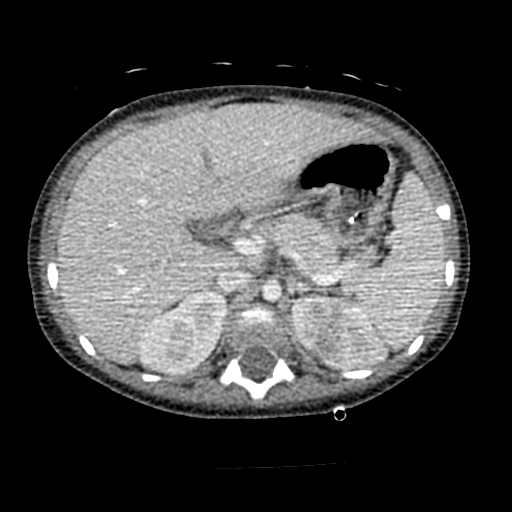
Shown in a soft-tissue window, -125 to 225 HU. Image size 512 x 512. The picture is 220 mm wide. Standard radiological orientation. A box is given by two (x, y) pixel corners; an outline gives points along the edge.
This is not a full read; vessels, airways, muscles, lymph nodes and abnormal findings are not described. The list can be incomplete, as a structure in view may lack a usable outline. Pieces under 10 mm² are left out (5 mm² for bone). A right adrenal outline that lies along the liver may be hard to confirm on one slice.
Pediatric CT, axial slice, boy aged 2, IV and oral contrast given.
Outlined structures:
Liver: outline (235, 103) (306, 106) (369, 126) (394, 143) (355, 140) (331, 145) (310, 155) (297, 167) (274, 207) (251, 212) (232, 207) (205, 219) (187, 220) (184, 226) (197, 241) (241, 255) (242, 266) (217, 274) (212, 287) (191, 291) (152, 316) (140, 336) (135, 362) (123, 364) (103, 356) (71, 318) (59, 290) (58, 237) (66, 206) (82, 170) (97, 152) (116, 139) (183, 114). Right kidney: outline (197, 291) (217, 292) (226, 303) (226, 315) (212, 351) (195, 368) (184, 374) (163, 374) (144, 368) (139, 358) (139, 345) (149, 322) (176, 308) (184, 298). The spinal canal is at (240, 344)-(273, 375). The pancreas is at outline (288, 214) (306, 216) (330, 228) (340, 249) (339, 265) (334, 271) (328, 274) (313, 271) (297, 251) (283, 243) (272, 241) (260, 232) (260, 226) (265, 220) (277, 219); (341, 267)-(376, 294). The stomach is at outline (353, 142) (384, 144) (395, 157) (395, 172) (387, 207) (375, 230) (360, 243) (347, 245) (341, 241) (326, 216) (330, 202) (328, 196) (292, 200) (287, 197) (287, 192) (297, 170) (307, 159) (328, 148). Left kidney: outline (312, 295) (357, 302) (386, 346) (384, 360) (368, 367) (337, 370) (306, 349) (295, 333) (291, 310) (296, 300). The spleen is at outline (408, 172) (414, 172) (423, 182) (441, 226) (443, 281) (439, 297) (419, 333) (406, 346) (393, 349) (376, 328) (358, 294) (392, 249) (394, 199). Bones: (48, 263)-(57, 288); (80, 336)-(94, 354); (144, 376)-(155, 379); outline (234, 359) (237, 361) (241, 376) (256, 384) (261, 384) (273, 376) (274, 368) (279, 360) (282, 360) (284, 362) (293, 376) (290, 380) (282, 378) (271, 385) (261, 397) (255, 398) (244, 386) (239, 383) (235, 381) (224, 383) (221, 380) (230, 362); (242, 311)-(270, 320); (344, 370)-(370, 378); (408, 336)-(422, 354); (436, 205)-(449, 219); (445, 261)-(454, 285). Skin surface: outline (220, 84) (306, 86) (374, 100) (399, 114) (425, 137) (453, 180) (467, 223) (470, 252) (469, 278) (457, 325) (446, 345) (432, 360) (371, 400) (334, 413) (297, 417) (208, 419) (178, 415) (133, 401) (85, 376) (55, 351) (42, 331) (30, 290) (27, 244) (38, 196) (56, 163) (86, 130) (128, 102) (164, 91).